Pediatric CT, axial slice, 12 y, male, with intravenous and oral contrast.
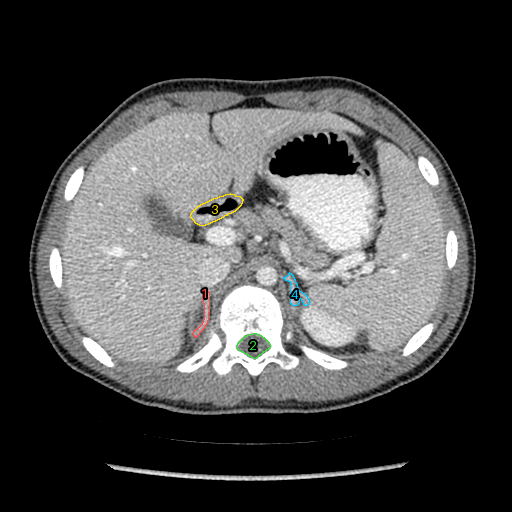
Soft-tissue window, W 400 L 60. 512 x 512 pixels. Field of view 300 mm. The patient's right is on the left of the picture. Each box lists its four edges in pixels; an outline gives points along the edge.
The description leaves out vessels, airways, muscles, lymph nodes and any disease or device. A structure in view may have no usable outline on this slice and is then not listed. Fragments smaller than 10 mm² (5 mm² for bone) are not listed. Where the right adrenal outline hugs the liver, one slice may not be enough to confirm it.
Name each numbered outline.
1: right adrenal gland
2: spinal canal
3: duodenum
4: left adrenal gland
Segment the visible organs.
| Structure | Location |
|---|---|
| Liver | outline (240, 108) (330, 112) (353, 122) (364, 134) (356, 135) (336, 128) (294, 133) (265, 154) (246, 193) (238, 195) (232, 188) (197, 204) (189, 214) (170, 204) (155, 190) (144, 192) (136, 210) (157, 236) (219, 248) (237, 247) (240, 256) (237, 261) (211, 256) (198, 264) (199, 300) (185, 317) (183, 343) (170, 360) (142, 362) (118, 357) (87, 333) (77, 320) (70, 301) (63, 243) (74, 200) (97, 160) (112, 146) (147, 124) (174, 113) (203, 112) (213, 116) |
| Gallbladder | outline (149, 192) (155, 193) (169, 206) (191, 220) (193, 224) (193, 236) (189, 241) (183, 240) (174, 235) (162, 236) (158, 234) (142, 217) (139, 211) (139, 204) (143, 196) |
| Duodenum | outline (230, 193) (236, 196) (240, 196) (243, 199) (241, 205) (235, 211) (205, 225) (199, 225) (195, 223) (190, 217) (191, 212) (200, 204) (213, 198) |
| Right adrenal gland | outline (203, 288) (209, 292) (208, 320) (204, 328) (195, 337) (192, 333) (202, 323) (204, 318) (204, 304) (202, 299) |
| Pancreas | outline (262, 202) (275, 207) (284, 219) (291, 218) (296, 228) (313, 243) (317, 252) (327, 253) (331, 256) (332, 260) (330, 263) (323, 269) (314, 270) (307, 268) (292, 256) (291, 247) (282, 234) (274, 228) (269, 231) (267, 236) (261, 233) (247, 235) (244, 226) (233, 214) (242, 208) |
| Spinal canal | left=236, top=333, right=270, bottom=358 |
| Stomach | outline (320, 129) (340, 130) (350, 137) (357, 151) (371, 165) (380, 191) (379, 224) (373, 243) (343, 255) (318, 251) (294, 220) (282, 215) (283, 198) (258, 175) (263, 159) (279, 143) (296, 134) |
| Left adrenal gland | outline (289, 272) (293, 275) (298, 289) (304, 293) (309, 299) (309, 304) (304, 305) (300, 298) (299, 303) (297, 305) (292, 305) (290, 303) (291, 283) (283, 278) |
| Left kidney | left=299, top=306, right=358, bottom=347 |
| Spleen | outline (379, 139) (398, 147) (429, 186) (441, 217) (445, 254) (443, 278) (432, 316) (402, 346) (386, 352) (372, 349) (363, 330) (316, 305) (308, 295) (308, 289) (313, 285) (335, 283) (346, 286) (377, 266) (376, 241) (385, 214) (378, 156) (374, 149) |
| Bones | left=49, top=248, right=62, bottom=287; outline (79, 168) (83, 170) (80, 186) (74, 196) (71, 199) (67, 200) (65, 198) (64, 193) (66, 185) (72, 174); outline (85, 337) (93, 340) (105, 351) (113, 363) (112, 366) (105, 365) (96, 359) (87, 350) (82, 341); outline (212, 332) (216, 334) (219, 338) (221, 346) (210, 356) (209, 359) (203, 365) (197, 369) (191, 372) (180, 371) (177, 368) (178, 366) (197, 353) (206, 345) (211, 338); outline (243, 286) (264, 289) (278, 302) (282, 317) (281, 345) (287, 354) (298, 359) (294, 367) (286, 369) (271, 361) (256, 375) (251, 374) (239, 362) (234, 363) (225, 374) (219, 374) (214, 369) (214, 361) (226, 347) (226, 334) (220, 327) (219, 317) (222, 304) with a hole (251, 332) (260, 334) (271, 344) (271, 347) (256, 359) (248, 357) (235, 347) (241, 337); outline (304, 346) (341, 360) (345, 362) (346, 365) (339, 369) (325, 368) (307, 356) (303, 349); outline (428, 324) (432, 325) (432, 330) (427, 339) (414, 351) (407, 355) (404, 355) (403, 350) (409, 340); outline (421, 157) (425, 158) (433, 166) (438, 178) (438, 182) (435, 185) (432, 185) (428, 182) (420, 171) (418, 166) (418, 160); left=445, top=231, right=457, bottom=267 |
| Skin surface | outline (304, 76) (349, 78) (374, 89) (410, 118) (447, 162) (471, 222) (475, 280) (467, 317) (446, 353) (427, 372) (396, 389) (356, 405) (315, 413) (178, 413) (134, 401) (69, 366) (53, 348) (38, 319) (29, 270) (30, 247) (40, 208) (56, 171) (67, 156) (124, 100) (150, 84) (175, 78) (275, 80) |